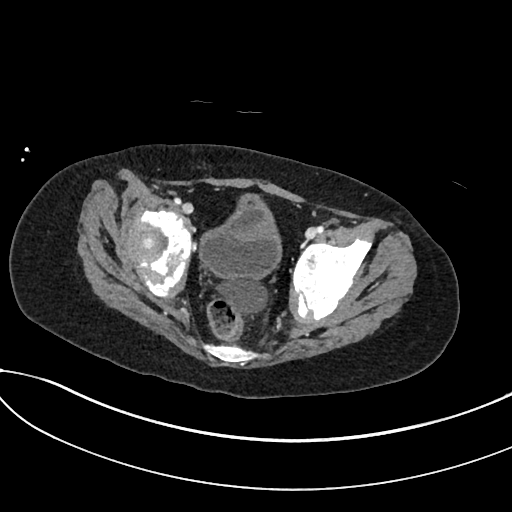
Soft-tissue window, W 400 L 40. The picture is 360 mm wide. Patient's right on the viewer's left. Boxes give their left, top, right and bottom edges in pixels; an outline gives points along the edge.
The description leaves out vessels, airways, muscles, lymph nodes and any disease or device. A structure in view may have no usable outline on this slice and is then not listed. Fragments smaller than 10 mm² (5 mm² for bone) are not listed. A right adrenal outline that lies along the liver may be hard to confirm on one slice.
Transverse CT slice, 12 y, male, with contrast.
Structures:
| Label | Position |
|---|---|
| Urinary bladder | outline (245, 193) (260, 195) (271, 210) (281, 239) (281, 258) (273, 270) (260, 280) (251, 277) (222, 279) (200, 260) (200, 237) (204, 232) (221, 226) (233, 214) (239, 198); 25.4 cm² |
| Rectum | left=207, top=298, right=243, bottom=342; 6.2 cm² |
| Right femoral head | left=141, top=233, right=155, bottom=249; 1.1 cm² |
| Other bones | outline (147, 211) (149, 211) (150, 212) (159, 212) (160, 211) (164, 211) (165, 212) (171, 212) (172, 213) (173, 213) (180, 220) (181, 220) (181, 224) (182, 225) (182, 226) (188, 232) (188, 233) (189, 234) (189, 240) (190, 241) (190, 248) (189, 249) (189, 254) (182, 261) (183, 262) (183, 270) (181, 273) (181, 275) (179, 277) (178, 280) (172, 286) (171, 286) (167, 290) (166, 293) (164, 295) (157, 295) (156, 294) (155, 294) (150, 289) (150, 288) (147, 283) (148, 282) (150, 282) (152, 284) (153, 284) (154, 285) (155, 285) (156, 284) (161, 284) (167, 277) (170, 277) (174, 273) (174, 272) (175, 271) (175, 270) (177, 268) (177, 267) (183, 260) (182, 259) (182, 254) (183, 253) (182, 252) (182, 251) (181, 250) (180, 250) (177, 253) (171, 253) (168, 256) (168, 259) (166, 262) (166, 266) (167, 267) (167, 270) (166, 271) (166, 272) (164, 274) (162, 274) (161, 273) (159, 273) (157, 271) (156, 271) (154, 269) (153, 269) (152, 268) (152, 267) (151, 266) (151, 264) (153, 262) (154, 262) (156, 260) (157, 260) (163, 254) (163, 253) (168, 247) (168, 244) (169, 243) (169, 239) (168, 238) (168, 237) (163, 232) (163, 231) (158, 226) (156, 226) (155, 225) (153, 225) (147, 221) (144, 221) (142, 219) (142, 216) (144, 214) (144, 213); left=207, top=346, right=248, bottom=361; outline (356, 240) (368, 242) (370, 246) (353, 275) (351, 284) (338, 300) (335, 308) (319, 319) (314, 317) (310, 309) (305, 315) (300, 315) (298, 303) (301, 293) (294, 286) (294, 271) (302, 254) (313, 244) (341, 248) (351, 245) |
| Skin surface | outline (146, 144) (219, 144) (247, 148) (339, 172) (394, 199) (443, 249) (455, 272) (459, 312) (455, 330) (443, 351) (418, 373) (372, 389) (335, 395) (242, 400) (120, 367) (68, 343) (32, 321) (18, 305) (9, 269) (12, 239) (27, 205) (52, 176) (67, 166) (93, 156) |